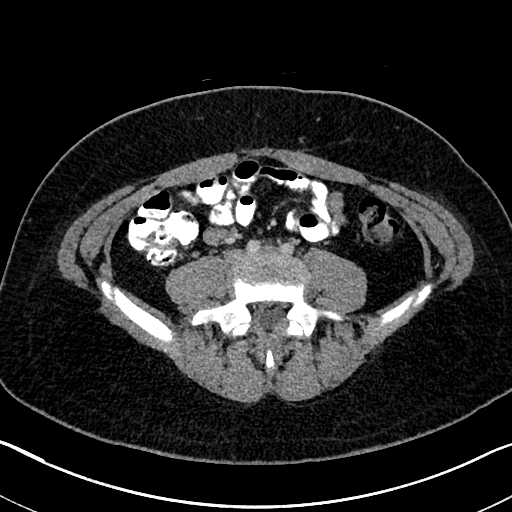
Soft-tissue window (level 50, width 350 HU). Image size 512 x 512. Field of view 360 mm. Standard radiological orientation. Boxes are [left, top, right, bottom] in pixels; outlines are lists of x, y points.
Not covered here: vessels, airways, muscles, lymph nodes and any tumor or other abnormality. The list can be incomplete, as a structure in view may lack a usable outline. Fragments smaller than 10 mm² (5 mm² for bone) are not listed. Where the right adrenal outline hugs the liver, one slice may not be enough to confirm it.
Pediatric CT, axial slice, male, 13 years old, contrast given.
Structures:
Large intestine: outline 165,188 178,199 187,202 194,210 199,234 195,241 182,251 177,263 168,267 157,267 130,246 127,240 127,229 136,209 152,194; [357, 195, 402, 250]
Small intestine: outline 248,157 263,165 292,168 321,180 330,189 340,190 344,197 343,214 350,220 348,227 342,228 339,235 320,242 307,241 289,231 285,227 286,213 294,206 307,208 312,196 309,193 292,193 266,177 257,177 250,185 258,203 247,229 238,223 232,226 210,225 207,222 210,209 207,204 194,207 174,192 175,188 193,190 201,179 222,176
Bones: [102, 283, 110, 296]; outline 116,290 123,294 133,304 160,321 169,330 171,335 170,339 164,340 153,335 131,319 117,304 114,293; outline 238,280 252,286 265,283 301,286 303,301 316,312 311,332 307,335 289,333 288,313 294,305 291,301 277,299 248,302 245,306 250,318 247,329 242,334 236,335 231,330 225,331 218,321 211,318 200,323 193,323 195,315 201,310 224,306 233,301 236,297 234,285; [266, 352, 273, 366]; [328, 313, 337, 317]; outline 408,299 410,299 409,304 402,313 389,321 384,321 383,318 387,312; [417, 287, 429, 302]
Skin surface: outline 226,86 289,86 302,90 360,94 413,115 454,147 487,183 510,215 510,393 436,433 381,451 294,465 217,465 169,459 91,439 31,411 1,387 1,272 24,212 42,180 76,142 105,122 159,100